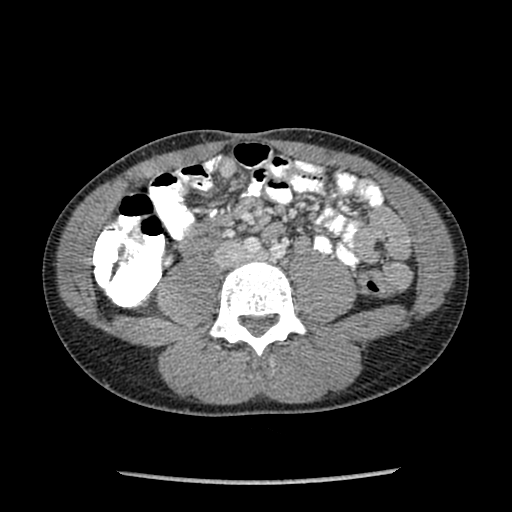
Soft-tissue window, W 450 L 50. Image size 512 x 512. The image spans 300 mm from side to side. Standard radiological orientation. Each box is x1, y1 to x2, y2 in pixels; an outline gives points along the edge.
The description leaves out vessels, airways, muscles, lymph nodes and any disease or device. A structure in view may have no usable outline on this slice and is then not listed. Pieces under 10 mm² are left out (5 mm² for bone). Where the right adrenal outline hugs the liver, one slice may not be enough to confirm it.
CT, axial slice, boy, 12 years old, IV and oral contrast given.
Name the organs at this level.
Small intestine and large intestine.
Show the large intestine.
Outline [138, 184, 147, 185, 151, 201, 170, 238, 173, 258, 142, 303, 122, 307, 105, 294, 98, 282, 92, 265, 93, 253, 100, 234, 120, 201, 130, 188]; x1=358 y1=267 x2=393 y2=298; 26.1 cm².
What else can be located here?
- Small intestine: outline [244, 140, 264, 142, 284, 156, 324, 166, 329, 180, 334, 172, 340, 170, 357, 178, 367, 176, 375, 180, 383, 193, 385, 206, 406, 226, 411, 254, 405, 264, 413, 272, 410, 284, 399, 291, 384, 272, 382, 262, 359, 263, 351, 268, 313, 246, 313, 231, 320, 230, 315, 225, 320, 208, 326, 204, 341, 212, 346, 209, 342, 203, 321, 195, 300, 194, 286, 205, 281, 205, 257, 195, 245, 195, 246, 171, 216, 177, 212, 191, 190, 190, 187, 193, 186, 202, 201, 215, 215, 206, 227, 205, 235, 220, 231, 225, 216, 227, 211, 232, 218, 240, 214, 249, 193, 257, 183, 255, 154, 203, 150, 180, 159, 172, 210, 158]; x1=261 y1=222 x2=285 y2=243; 58.3 cm²
- Bones: outline [251, 262, 264, 262, 284, 275, 290, 288, 294, 315, 304, 329, 302, 333, 291, 331, 284, 339, 270, 342, 259, 354, 243, 340, 230, 342, 211, 333, 219, 315, 222, 287, 227, 276] with a hole [268, 313, 277, 313, 280, 319, 259, 337, 253, 336, 237, 321, 242, 314]
- Skin surface: outline [279, 128, 323, 130, 370, 146, 414, 173, 448, 207, 465, 241, 469, 280, 461, 318, 444, 350, 417, 377, 389, 393, 354, 405, 309, 413, 223, 417, 186, 415, 145, 407, 104, 388, 69, 354, 54, 328, 46, 305, 42, 281, 44, 251, 62, 210, 106, 167, 158, 138, 190, 130, 253, 135]